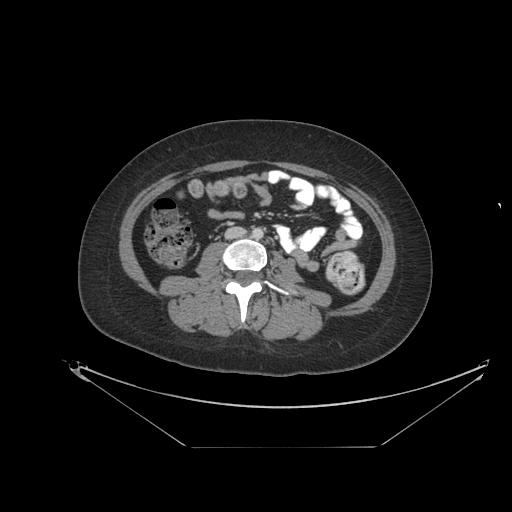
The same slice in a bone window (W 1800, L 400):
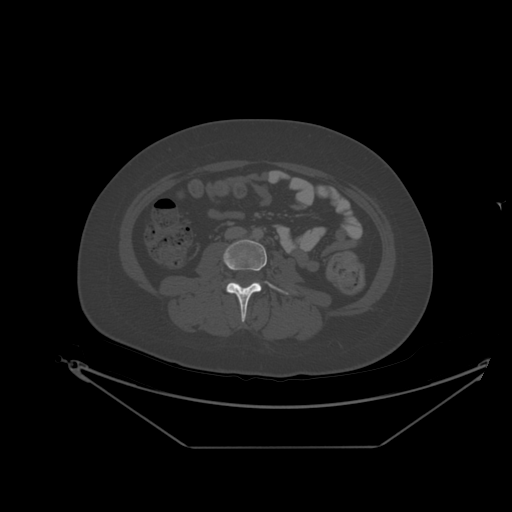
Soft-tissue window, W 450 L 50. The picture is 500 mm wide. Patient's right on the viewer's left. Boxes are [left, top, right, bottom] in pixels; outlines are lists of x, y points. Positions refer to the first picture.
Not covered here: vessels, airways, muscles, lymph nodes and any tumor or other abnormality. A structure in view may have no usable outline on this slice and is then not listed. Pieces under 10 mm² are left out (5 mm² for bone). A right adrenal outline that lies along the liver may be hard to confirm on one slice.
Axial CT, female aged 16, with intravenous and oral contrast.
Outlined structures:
[{"structure": "large intestine", "location": ["outline 178,185 182,187 185,194 179,199 177,208 179,213 185,216 191,224 193,242 187,250 186,263 178,269 167,269 152,260 145,246 143,233 153,201", "outline 193,178 198,178 203,183 203,194 199,197 193,196 187,187 188,182", "outline 218,180 221,180 227,184 229,190 226,195 218,195 214,192 212,186", "outline 238,181 243,182 246,188 246,194 241,198 236,197 232,191 234,184", "outline 345,251 351,251 355,253 359,261 364,265 364,286 360,291 353,294 342,292 337,285 333,281 329,280 326,276 326,267 331,257 336,253"]},
{"structure": "small intestine", "location": ["outline 208,182 211,183 211,190 215,198 214,201 210,199 206,192 206,184", "outline 210,208 216,209 222,213 227,210 239,211 244,213 245,216 243,219 213,219 207,215 207,212", "outline 275,169 292,177 302,178 314,186 329,184 335,187 349,201 354,215 361,223 362,234 356,246 351,249 336,250 325,257 320,257 323,249 336,240 335,231 344,218 343,215 335,211 335,208 329,203 328,197 319,198 314,195 313,202 306,208 293,209 290,206 296,202 294,196 297,191 288,187 290,182 288,179 283,178 275,183 254,180 258,185 266,184 271,195 270,204 262,206 259,204 262,197 248,182 237,179 233,182 230,190 230,186 225,181 225,178 229,176 252,173 259,175 264,171", "outline 274,224 281,224 289,228 292,239 315,226 324,226 327,229 316,244 307,253 307,256 311,261 316,261 319,263 319,268 317,270 309,271 305,267 300,266 294,257 282,247 278,234 273,226"]},
{"structure": "bones", "location": ["outline 244,239 252,240 255,242 256,241 262,245 265,250 265,265 256,271 252,269 230,269 223,260 223,255 226,249 234,242", "outline 231,281 238,283 242,287 245,287 255,281 261,286 261,289 258,292 254,292 249,297 246,316 243,321 241,320 240,306 237,296 234,293 229,293 226,290 227,284", "outline 267,283 287,293 279,291 271,287"]},
{"structure": "skin surface", "location": ["outline 242,119 305,122 343,134 374,152 403,184 429,239 431,289 415,327 387,355 356,369 321,375 300,373 272,377 220,373 186,367 125,345 100,332 87,318 78,293 78,255 90,211 108,183 137,154 171,134 208,122"]}]